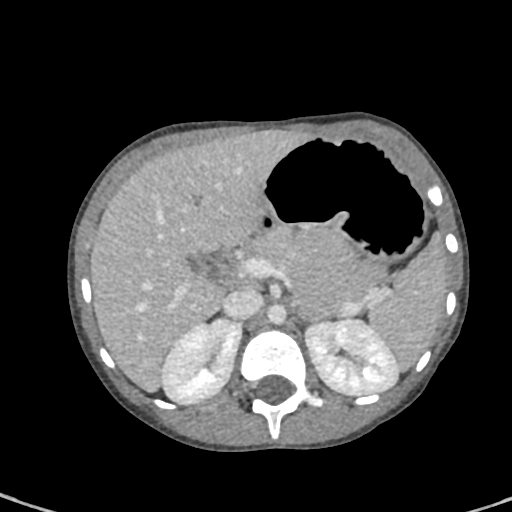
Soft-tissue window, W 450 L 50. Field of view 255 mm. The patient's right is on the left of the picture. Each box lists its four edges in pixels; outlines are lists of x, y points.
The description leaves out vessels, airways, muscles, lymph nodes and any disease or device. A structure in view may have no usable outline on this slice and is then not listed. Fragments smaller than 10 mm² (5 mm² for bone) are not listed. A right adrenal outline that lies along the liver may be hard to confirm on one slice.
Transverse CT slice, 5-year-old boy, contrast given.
On this slice:
[{"structure": "spinal canal", "location": ["left=256, top=376, right=291, bottom=403"]},
{"structure": "liver", "location": ["outline (270, 130) (306, 132) (308, 135) (280, 153) (265, 171) (259, 185) (257, 222) (247, 234) (233, 245) (201, 251) (187, 260) (192, 272) (217, 284) (221, 290) (221, 304) (213, 314) (190, 325) (173, 341) (159, 367) (158, 388) (153, 392) (147, 391) (117, 363) (98, 324) (90, 260) (102, 217) (120, 188) (147, 162) (186, 148)", "left=227, top=279, right=263, bottom=290"]},
{"structure": "gallbladder", "location": ["left=191, top=258, right=218, bottom=277"]},
{"structure": "spleen", "location": ["outline (436, 231) (447, 257) (444, 311) (427, 347) (409, 368) (401, 372) (393, 349) (370, 323) (370, 310) (393, 289) (396, 274) (421, 252)"]},
{"structure": "stomach", "location": ["outline (316, 135) (367, 138) (404, 168) (420, 190) (428, 215) (426, 233) (414, 251) (394, 263) (380, 265) (328, 226) (289, 225) (273, 231) (260, 227) (261, 189) (267, 172) (279, 157)"]},
{"structure": "pancreas", "location": ["left=243, top=228, right=296, bottom=273", "left=338, top=260, right=386, bottom=302"]},
{"structure": "duodenum", "location": ["left=220, top=248, right=232, bottom=276"]},
{"structure": "small intestine", "location": ["outline (299, 227) (328, 228) (361, 257) (336, 290) (337, 312) (316, 322) (310, 322) (300, 314) (295, 289) (289, 278) (298, 258) (296, 229)"]},
{"structure": "right kidney", "location": ["outline (218, 318) (232, 320) (242, 326) (241, 339) (227, 383) (204, 401) (188, 405) (174, 402) (166, 395) (161, 383) (161, 370) (168, 352) (191, 328) (202, 323) (210, 324)"]},
{"structure": "left kidney", "location": ["outline (343, 319) (363, 321) (391, 350) (397, 363) (398, 378) (387, 390) (365, 395) (342, 393) (330, 388) (317, 372) (306, 345) (305, 331) (317, 322)"]},
{"structure": "bones", "location": ["left=82, top=279, right=91, bottom=302", "left=100, top=348, right=114, bottom=367", "left=155, top=400, right=174, bottom=409", "outline (268, 331) (281, 332) (296, 343) (305, 365) (306, 391) (322, 401) (321, 405) (314, 405) (307, 399) (303, 399) (293, 411) (281, 417) (279, 432) (275, 438) (270, 432) (267, 418) (252, 409) (253, 402) (259, 399) (271, 406) (276, 406) (296, 392) (295, 384) (280, 374) (272, 373) (256, 380) (249, 380) (241, 372) (242, 359) (247, 345) (253, 338)", "left=356, top=394, right=378, bottom=404", "left=416, top=351, right=430, bottom=371", "left=428, top=186, right=442, bottom=205", "left=445, top=234, right=457, bottom=252", "left=446, top=293, right=455, bottom=314"]},
{"structure": "skin surface", "location": ["outline (342, 112) (374, 114) (404, 128) (431, 156) (453, 192) (466, 235) (469, 288) (463, 323) (452, 346) (424, 389) (407, 407) (345, 443) (312, 449) (215, 451) (183, 443) (149, 426) (124, 408) (101, 382) (80, 345) (72, 321) (67, 281) (68, 247) (74, 220) (90, 187) (121, 150) (164, 126) (193, 121) (278, 120)"]}]